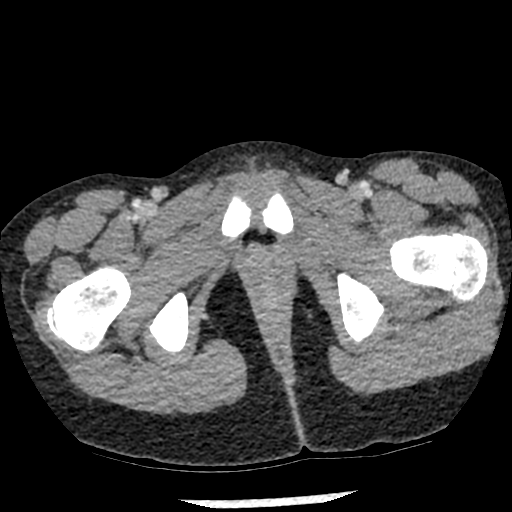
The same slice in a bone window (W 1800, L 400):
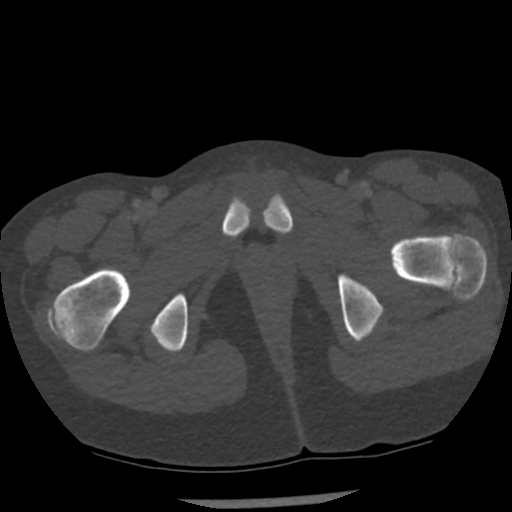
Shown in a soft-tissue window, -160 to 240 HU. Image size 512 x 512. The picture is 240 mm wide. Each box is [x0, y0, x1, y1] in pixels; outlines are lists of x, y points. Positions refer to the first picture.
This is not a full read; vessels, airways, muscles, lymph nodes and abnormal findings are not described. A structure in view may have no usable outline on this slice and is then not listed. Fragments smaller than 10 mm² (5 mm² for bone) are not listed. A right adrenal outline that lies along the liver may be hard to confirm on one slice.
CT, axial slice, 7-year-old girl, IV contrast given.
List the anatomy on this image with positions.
Rectum: outline 258,260 279,262 286,271 284,337 283,345 279,348 272,347 268,341 247,277 248,266
Right proximal femur: outline 101,269 113,269 123,275 129,288 129,298 108,324 98,344 91,350 83,351 63,341 51,329 47,314 62,289
Left proximal femur: outline 454,233 475,238 485,251 485,278 472,298 460,302 450,290 409,281 395,273 390,255 394,243 412,236
Other bones: [149, 293, 188, 352]; [221, 197, 250, 237]; [262, 193, 293, 233]; [337, 274, 383, 341]
Skin surface: outline 245,141 283,142 334,156 361,156 391,150 436,152 469,161 496,180 510,209 510,302 479,378 456,413 440,429 412,441 354,451 308,452 249,465 200,467 134,458 90,445 74,434 49,405 24,362 1,302 1,227 36,198 74,180 96,174 158,176 210,150